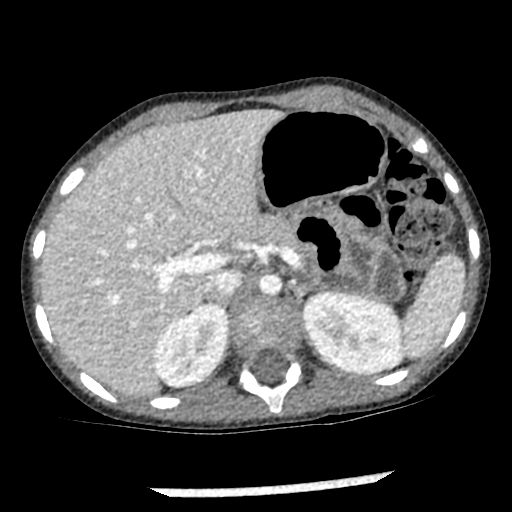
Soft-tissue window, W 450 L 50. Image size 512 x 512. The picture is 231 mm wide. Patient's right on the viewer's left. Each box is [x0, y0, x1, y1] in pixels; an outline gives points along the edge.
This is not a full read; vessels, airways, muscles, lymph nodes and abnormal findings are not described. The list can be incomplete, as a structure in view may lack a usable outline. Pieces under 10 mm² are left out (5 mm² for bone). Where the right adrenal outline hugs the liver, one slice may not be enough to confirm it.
Transverse CT slice, 4-year-old male, IV contrast given.
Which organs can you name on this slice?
Liver, right kidney, pancreas, vertebral canal, stomach, small bowel, left adrenal, left kidney, large bowel and spleen.
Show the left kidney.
Outline 322,291 344,293 389,306 397,315 401,327 401,362 377,373 358,375 323,357 312,344 304,326 306,302.
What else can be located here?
- Liver: outline 248,110 278,110 282,113 266,129 259,145 255,174 256,210 251,226 229,249 175,255 157,266 156,290 160,294 169,291 177,276 205,274 201,301 168,322 155,339 152,361 160,385 158,391 148,396 117,391 90,375 66,354 48,320 43,297 42,263 54,215 91,170 134,135 165,124
- Right kidney: outline 205,304 219,305 227,316 228,330 222,355 214,369 197,383 188,387 172,387 156,372 156,342 166,326
- Pancreas: outline 260,213 267,214 284,225 302,247 302,250 296,251 288,245 280,242 253,243 245,241 246,236 254,224 256,216
- Vertebral canal: [252, 348, 286, 383]
- Stomach: outline 309,107 353,112 379,126 385,139 383,167 377,178 366,187 303,203 283,212 268,211 262,206 257,191 262,142 274,123 293,111
- Small bowel: outline 353,193 366,193 378,201 390,248 403,263 423,272 417,289 401,301 317,287 299,278 305,248 290,229 289,217 300,209
- Left adrenal: [296, 286, 314, 304]
- Large bowel: outline 390,134 398,137 441,179 455,213 451,232 426,267 405,262 394,249 386,230 381,176 387,162 387,139
- Spleen: outline 448,253 458,255 463,262 465,281 459,309 448,330 433,349 417,359 407,360 404,356 403,318 414,304 422,282 433,263 441,255
- Bone: [33, 230, 46, 257]; [36, 305, 52, 342]; [60, 168, 84, 194]; outline 82,372 94,379 116,400 114,402 107,400 87,388 80,379 80,374; [151, 397, 179, 409]; outline 293,363 297,363 299,366 300,374 295,384 283,396 281,402 281,409 278,412 271,411 270,406 260,396 245,389 244,385 240,381 241,374 245,369 255,378 255,380 260,386 266,386 270,389 273,389 280,386 286,381 285,375; [375, 370, 407, 385]; [412, 138, 427, 152]; [443, 312, 465, 347]; [444, 173, 458, 192]; [468, 229, 479, 258]
- Body surface (skin): outline 310,77 350,80 390,99 437,139 464,175 483,214 490,254 485,302 469,342 456,360 418,394 401,403 372,411 265,427 173,429 120,421 91,409 62,385 42,359 28,329 22,303 24,240 51,182 97,131 145,100 174,92 239,90